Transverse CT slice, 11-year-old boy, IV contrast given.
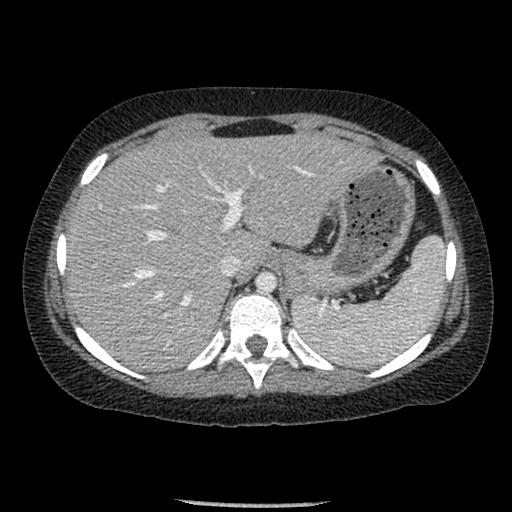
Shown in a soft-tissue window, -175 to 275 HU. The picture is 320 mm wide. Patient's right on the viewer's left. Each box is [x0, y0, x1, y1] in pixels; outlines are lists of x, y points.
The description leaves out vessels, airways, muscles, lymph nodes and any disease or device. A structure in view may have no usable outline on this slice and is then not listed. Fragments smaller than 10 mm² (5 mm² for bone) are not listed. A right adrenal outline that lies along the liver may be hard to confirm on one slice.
Outlined structures:
[{"structure": "liver", "location": ["outline 276,134 335,137 372,149 384,158 352,174 334,190 313,237 306,245 274,241 248,278 230,282 211,334 185,364 174,369 152,371 137,369 116,359 83,327 70,305 65,286 64,268 70,232 80,200 90,183 119,156 160,140"]},
{"structure": "spinal canal", "location": ["[247, 336, 265, 353]"]},
{"structure": "stomach", "location": ["outline 377,164 402,173 413,191 412,222 395,258 372,278 343,291 324,294 289,289 282,274 267,264 267,252 271,248 281,248 307,256 328,254 334,248 340,230 338,223 326,211 330,200 349,179"]},
{"structure": "spleen", "location": ["outline 430,234 439,235 445,244 446,285 435,320 427,332 407,349 378,367 352,369 325,359 298,336 291,320 291,302 297,294 306,293 346,304 378,301 399,282 411,265 416,245"]},
{"structure": "bones", "location": ["[56, 235, 66, 272]", "outline 77,328 82,329 89,335 121,366 142,377 136,377 116,369 96,357 81,342 76,332", "outline 103,154 105,154 106,157 100,170 90,181 87,183 82,183 82,176 88,166 96,158", "outline 218,331 221,332 224,338 223,344 218,352 208,363 200,367 190,369 189,365 205,349", "outline 252,295 267,298 278,308 281,342 288,351 288,357 293,358 293,363 285,357 276,356 272,359 264,355 268,342 264,336 258,333 248,336 244,342 250,353 249,356 242,361 235,357 220,361 220,357 231,342 230,313 234,303 243,297", "outline 248,362 254,364 264,363 267,366 261,379 261,383 258,387 256,387 254,384 254,380 245,366 245,364", "outline 291,330 293,330 310,349 324,359 331,367 329,369 321,369 312,365 305,364 292,348 288,340 288,336", "outline 424,336 429,337 427,344 422,351 412,360 388,373 375,377 370,376 370,374 380,369 409,349", "outline 418,161 423,163 435,178 439,187 439,191 437,193 433,192 429,188 420,175 416,164", "[447, 243, 456, 279]"]},
{"structure": "skin surface", "location": ["outline 200,86 279,86 360,92 401,106 433,133 471,193 485,234 493,283 493,320 487,354 478,374 461,393 441,403 404,407 344,421 221,427 101,409 79,401 54,381 32,342 22,297 26,240 44,191 73,140 100,113 141,94"]}]